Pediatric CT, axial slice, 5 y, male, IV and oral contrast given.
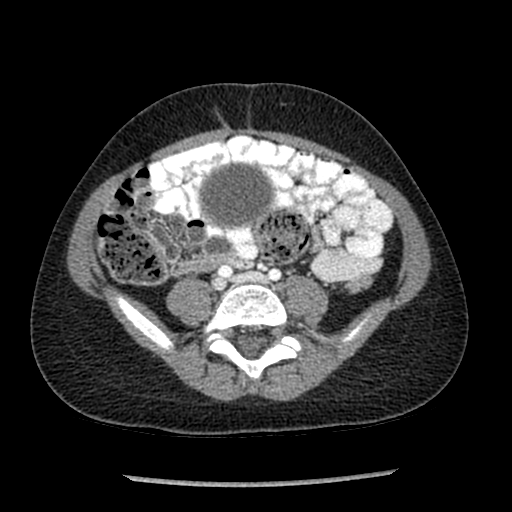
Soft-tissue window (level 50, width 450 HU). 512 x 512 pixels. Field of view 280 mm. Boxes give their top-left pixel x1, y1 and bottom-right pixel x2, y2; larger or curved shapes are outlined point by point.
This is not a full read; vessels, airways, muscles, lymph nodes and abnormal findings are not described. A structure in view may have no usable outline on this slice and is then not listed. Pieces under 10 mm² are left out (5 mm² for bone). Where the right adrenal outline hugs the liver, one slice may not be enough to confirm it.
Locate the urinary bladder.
Outline [228, 162, 246, 162, 259, 166, 271, 179, 274, 190, 270, 208, 252, 223, 237, 229, 223, 229, 212, 225, 203, 215, 199, 204, 200, 187, 207, 174]; about 12.2 cm² on this slice.
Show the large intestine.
Outline [278, 210, 294, 211, 319, 230, 321, 244, 316, 252, 308, 253, 293, 263, 286, 265, 271, 263, 262, 256, 254, 239, 254, 227, 264, 216]; outline [364, 277, 373, 278, 371, 284, 366, 288, 359, 290, 356, 293, 349, 293, 344, 290, 343, 284, 345, 282]; about 9.5 cm² on this slice.
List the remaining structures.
Small intestine: outline [241, 135, 318, 154, 361, 175, 392, 215, 392, 225, 383, 235, 383, 259, 379, 270, 334, 282, 317, 278, 312, 272, 311, 261, 324, 246, 320, 227, 298, 210, 274, 204, 276, 183, 264, 167, 254, 161, 234, 159, 216, 164, 206, 172, 196, 191, 196, 202, 199, 213, 212, 227, 222, 231, 248, 229, 251, 232, 256, 251, 254, 264, 242, 269, 223, 263, 208, 271, 171, 277, 156, 285, 116, 280, 100, 258, 95, 243, 98, 215, 116, 187, 150, 162]; about 75.7 cm² on this slice
Skeleton: outline [119, 298, 122, 298, 126, 301, 165, 335, 171, 343, 167, 348, 159, 345, 134, 325, 133, 322, 127, 317, 120, 307, 118, 302]; outline [240, 286, 260, 286, 269, 290, 283, 306, 286, 315, 285, 321, 276, 325, 239, 323, 226, 328, 213, 328, 207, 331, 206, 327, 214, 318, 224, 296, 230, 289, 233, 290]; outline [285, 336, 294, 338, 300, 345, 300, 348, 295, 352, 295, 357, 283, 358, 267, 365, 256, 378, 251, 377, 227, 354, 218, 353, 210, 349, 211, 343, 217, 339, 221, 339, 231, 344, 238, 353, 247, 360, 257, 360, 269, 349, 273, 348, 277, 344, 280, 344, 281, 339]; x1=211 y1=334 x2=217 y2=338; x1=350 y1=330 x2=355 y2=336
Outer skin contour: outline [264, 82, 305, 86, 344, 102, 381, 133, 406, 166, 443, 230, 463, 285, 467, 340, 455, 373, 426, 404, 397, 419, 368, 426, 187, 437, 154, 429, 113, 427, 83, 416, 65, 404, 44, 379, 34, 357, 30, 335, 36, 280, 60, 212, 105, 144, 150, 104, 194, 86]